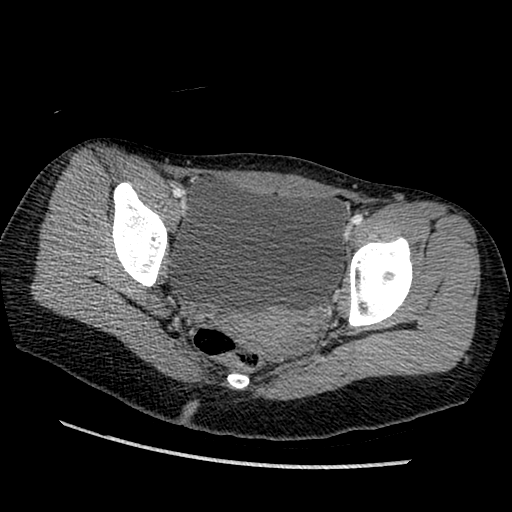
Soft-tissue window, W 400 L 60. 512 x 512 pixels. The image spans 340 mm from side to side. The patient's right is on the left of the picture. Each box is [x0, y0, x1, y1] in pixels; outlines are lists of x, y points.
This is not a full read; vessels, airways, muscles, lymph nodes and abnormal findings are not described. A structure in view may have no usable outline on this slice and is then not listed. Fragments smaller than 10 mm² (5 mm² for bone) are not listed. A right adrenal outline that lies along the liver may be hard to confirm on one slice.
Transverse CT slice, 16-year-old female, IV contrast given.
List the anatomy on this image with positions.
Urinary bladder: outline 205,175 261,196 277,196 296,202 337,197 343,202 347,211 343,231 343,270 326,302 310,308 233,310 208,303 181,301 174,295 169,281 172,249 186,213 190,183 194,178
Rectum: outline 198,325 212,326 228,335 242,347 255,350 263,360 260,369 250,374 242,373 218,363 199,352 194,347 191,337 192,330
Uterus and cervix: outline 317,308 323,309 323,319 310,346 300,353 281,357 275,361 268,360 256,349 240,343 220,322 220,317 226,312 247,313 272,309 312,310
Skeleton: outline 123,182 131,186 138,199 159,217 166,229 164,254 156,279 149,286 134,279 125,270 115,251 112,236 115,214 114,191; outline 231,374 245,376 248,379 247,384 240,388 233,386 228,380 228,376; outline 398,238 403,238 407,242 410,253 412,279 406,296 394,312 381,321 368,325 351,325 349,271 352,258 368,243 387,243
Outer skin contour: outline 94,138 128,140 178,154 253,152 292,156 370,182 428,192 464,209 490,235 510,278 510,296 495,344 469,395 445,411 381,429 353,431 314,441 252,441 202,433 155,419 24,351 14,338 1,296 1,231 38,174 66,150